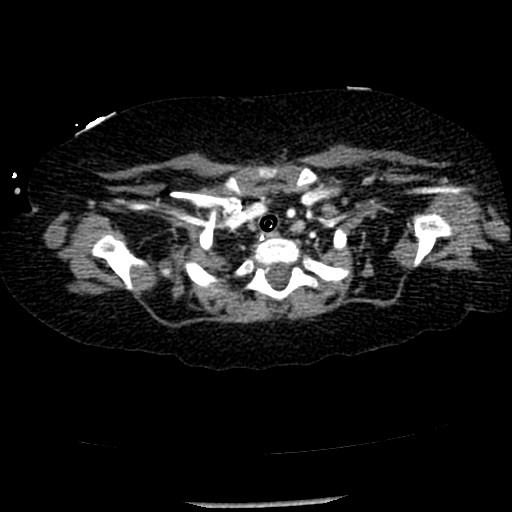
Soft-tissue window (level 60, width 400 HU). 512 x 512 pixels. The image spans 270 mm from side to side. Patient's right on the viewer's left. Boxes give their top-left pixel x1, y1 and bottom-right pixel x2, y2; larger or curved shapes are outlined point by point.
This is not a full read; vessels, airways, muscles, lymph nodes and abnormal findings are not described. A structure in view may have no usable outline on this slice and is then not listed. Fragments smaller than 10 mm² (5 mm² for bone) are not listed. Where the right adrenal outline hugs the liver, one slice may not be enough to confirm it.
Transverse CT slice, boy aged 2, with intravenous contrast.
On this slice:
Spinal canal: x1=267 y1=264 x2=288 y2=287. The esophagus is at x1=257 y1=230 x2=279 y2=240. Bones: outline [107, 235, 110, 235, 114, 239, 120, 241, 131, 255, 143, 262, 142, 264, 132, 264, 129, 267, 129, 279, 131, 287, 128, 287, 124, 280, 115, 272, 105, 258, 95, 255, 92, 251, 94, 246, 103, 237]; outline [188, 263, 197, 264, 215, 280, 211, 281, 206, 286, 201, 286, 196, 283, 190, 277, 187, 271, 186, 264]; x1=200 y1=212 x2=215 y2=249; x1=227 y1=178 x2=239 y2=192; x1=237 y1=260 x2=253 y2=274; outline [296, 267, 299, 268, 305, 275, 314, 279, 317, 284, 315, 286, 307, 284, 299, 285, 281, 298, 272, 297, 256, 289, 248, 287, 248, 285, 253, 280, 256, 271, 260, 268, 264, 271, 264, 277, 271, 288, 280, 292, 284, 290, 288, 285, 292, 271]; x1=255 y1=238 x2=297 y2=263; x1=260 y1=167 x2=275 y2=177; x1=298 y1=169 x2=315 y2=185; outline [306, 259, 310, 259, 330, 267, 341, 268, 346, 270, 347, 274, 338, 280, 326, 280, 306, 267, 304, 264, 304, 260]; x1=334 y1=229 x2=346 y2=248; outline [433, 214, 441, 218, 447, 224, 450, 228, 450, 233, 448, 235, 440, 235, 436, 237, 431, 249, 416, 264, 414, 262, 418, 249, 419, 238, 415, 234, 415, 221, 419, 217]. The skin surface is at outline [342, 87, 371, 88, 405, 98, 459, 125, 484, 145, 510, 212, 510, 298, 500, 309, 473, 314, 448, 329, 425, 333, 365, 353, 329, 357, 306, 365, 214, 370, 164, 355, 103, 348, 75, 341, 30, 314, 1, 284, 1, 226, 14, 215, 31, 208, 27, 179, 38, 162, 90, 122, 112, 112, 166, 98, 264, 95].